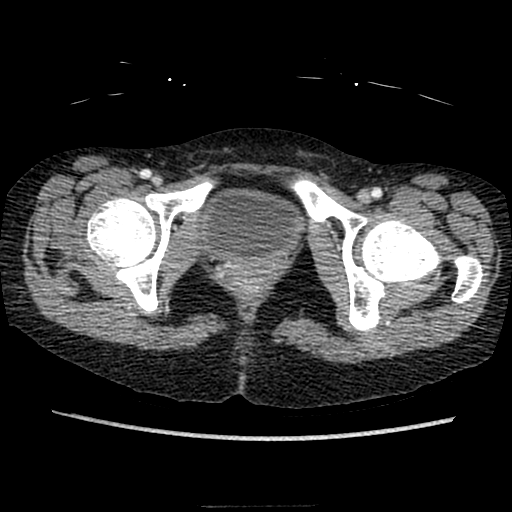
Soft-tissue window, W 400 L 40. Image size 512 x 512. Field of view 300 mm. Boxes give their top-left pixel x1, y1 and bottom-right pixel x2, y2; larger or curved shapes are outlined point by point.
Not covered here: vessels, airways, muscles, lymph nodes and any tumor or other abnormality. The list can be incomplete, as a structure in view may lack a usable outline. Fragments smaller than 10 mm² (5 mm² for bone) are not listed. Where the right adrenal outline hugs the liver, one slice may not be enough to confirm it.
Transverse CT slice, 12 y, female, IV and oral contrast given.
Outlined structures:
| Label | Position |
|---|---|
| Urinary bladder | outline [226, 189, 262, 191, 295, 205, 302, 215, 303, 225, 294, 250, 281, 259, 271, 261, 228, 261, 208, 255, 200, 237, 203, 213, 210, 198] |
| Rectum | x1=225 y1=271 x2=270 y2=309 |
| Right femoral head | outline [122, 197, 141, 205, 151, 216, 155, 228, 150, 252, 142, 260, 130, 266, 110, 264, 93, 250, 87, 238, 87, 225, 93, 212, 103, 203] |
| Left proximal femur | outline [385, 222, 399, 222, 422, 236, 437, 252, 439, 256, 437, 265, 429, 272, 408, 280, 383, 281, 374, 276, 364, 263, 362, 247, 368, 233, 377, 225]; x1=451 y1=256 x2=481 y2=302 |
| Other bones | outline [204, 182, 207, 182, 210, 188, 201, 205, 192, 212, 179, 211, 172, 218, 168, 242, 156, 274, 155, 291, 158, 303, 154, 310, 148, 312, 140, 306, 128, 286, 116, 276, 123, 267, 130, 267, 151, 259, 160, 243, 160, 214, 147, 205, 145, 198, 149, 194, 183, 191]; outline [303, 180, 315, 184, 336, 203, 367, 220, 353, 239, 351, 255, 356, 266, 361, 267, 384, 287, 384, 295, 378, 300, 379, 318, 373, 327, 366, 330, 357, 329, 349, 320, 349, 284, 342, 259, 346, 228, 334, 215, 327, 216, 321, 222, 312, 218, 296, 190, 296, 185] |
| Outer skin contour | outline [232, 128, 289, 130, 373, 162, 387, 165, 421, 162, 446, 166, 482, 178, 494, 186, 510, 211, 511, 271, 510, 299, 489, 356, 476, 367, 409, 393, 350, 405, 277, 409, 237, 398, 218, 403, 188, 403, 139, 393, 99, 377, 47, 351, 10, 320, 1, 299, 1, 211, 12, 187, 23, 174, 45, 158, 74, 148, 148, 149] |